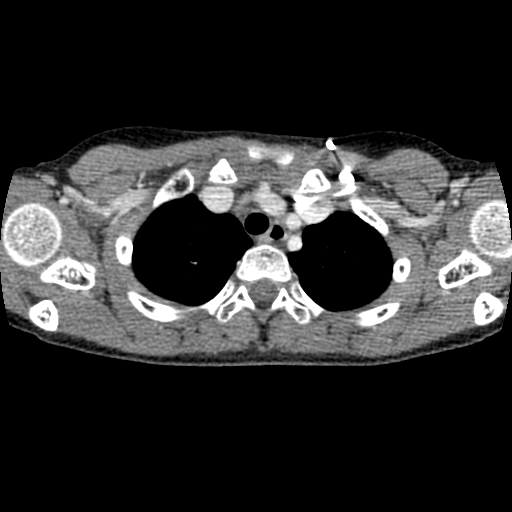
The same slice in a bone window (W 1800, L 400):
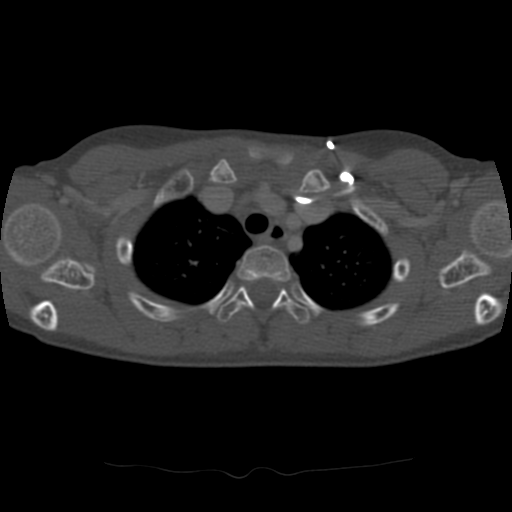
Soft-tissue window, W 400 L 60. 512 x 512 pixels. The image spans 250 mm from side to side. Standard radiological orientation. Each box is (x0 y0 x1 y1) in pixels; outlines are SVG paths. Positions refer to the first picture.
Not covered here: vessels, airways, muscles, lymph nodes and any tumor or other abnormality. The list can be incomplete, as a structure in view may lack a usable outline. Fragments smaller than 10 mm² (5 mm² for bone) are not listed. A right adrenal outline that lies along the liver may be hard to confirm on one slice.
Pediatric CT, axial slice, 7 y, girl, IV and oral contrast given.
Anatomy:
The vertebral canal is at outline M258 280H269L276 287V295L272 302L267 306L256 304L250 295L249 291L251 285Z. The right lung is at outline M189 194L214 213H230L237 217L241 232L253 241L221 289L208 301L196 306L150 291L139 281L132 267L134 238L149 215L165 202Z. The left lung is at outline M336 212H349L372 227L389 250L392 262L391 277L375 298L342 310H330L318 304L302 287L288 259L292 252L302 248V233L307 226L318 224Z. Esophagus: outline M275 221L281 222L285 228V237L283 242L281 244L256 243L254 241V237L257 235L265 234L272 223Z. The bone is at outline M23 204H38L46 208L53 214L59 224L61 245L55 257L45 263L21 264L12 258L2 242L4 221Z; outline M43 300H50L57 311L58 321L56 328L54 330H48L37 325L30 317L31 308Z; outline M68 257L81 263L82 265L88 264L93 267L94 284L91 287L86 290L70 289L55 282L43 281L40 278L41 274L54 262L61 258L64 259Z; (115 236 132 263); outline M133 291L142 297L169 307L174 312L173 314L175 316V319L169 321H160L152 319L145 315L133 304L129 298L130 292Z; outline M184 169H186L193 177L192 188L186 193L162 201L158 204H154V199L164 182L168 178H170L174 173H177Z; outline M228 282H231L233 285L231 293L232 295L240 286H243L253 302V307L251 308L243 305L229 319L221 321L217 317V309L213 313H210L209 310L204 306L213 299Z; outline M223 158L233 170L234 178H232L229 182H213L209 179L210 172L212 168Z; outline M261 245L271 246L283 254L291 274L289 279L285 281H277L268 277H262L249 281L242 279L237 275L245 254L249 250Z; outline M250 144H256L261 148L267 150L273 147L288 150L292 153V158L288 163H281L273 161L271 159L253 157L247 151V146Z; outline M296 283L307 296L321 309L316 315L310 310L309 319L304 323L294 321L284 305L276 308L272 307L273 302L282 288L285 289L288 296L292 299L293 297L291 288Z; outline M311 169L320 170L329 182V185H324L318 191L304 193L302 191L303 184L301 182L305 174Z; outline M355 199L361 200V202L364 205L371 207L372 210L385 223L387 226V232L385 234L360 217L352 209L351 200Z; outline M388 303H397L398 305L395 312L391 316L372 326L364 325L361 323L364 319L361 315L363 312Z; (393 258 410 281); outline M463 250H467L475 254L480 260L490 267L491 271L486 275L474 277L461 286L457 285L453 287L443 288L438 278L440 269L459 256Z; outline M492 201H502L506 208L510 255L504 258L479 253L477 245L471 237L472 233L470 226L475 213L482 206Z; outline M483 292H487L496 298L502 305V309L501 312L491 321L483 324H478L475 322L473 308L476 299Z. The body surface (skin) is at outline M137 125L325 137L390 130L420 136L458 156L488 164L495 171L510 208V302L499 326L488 337L465 347L375 366L155 365L84 353L53 345L26 333L11 321L1 302V208L14 177L23 168L54 158L94 134Z.